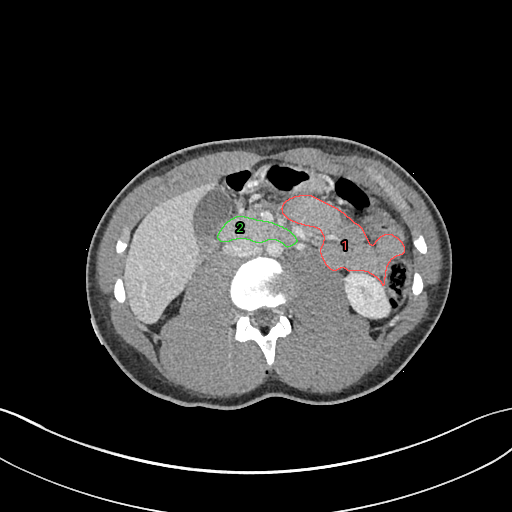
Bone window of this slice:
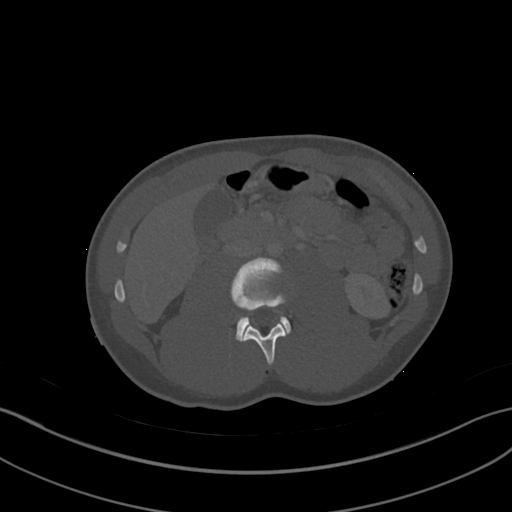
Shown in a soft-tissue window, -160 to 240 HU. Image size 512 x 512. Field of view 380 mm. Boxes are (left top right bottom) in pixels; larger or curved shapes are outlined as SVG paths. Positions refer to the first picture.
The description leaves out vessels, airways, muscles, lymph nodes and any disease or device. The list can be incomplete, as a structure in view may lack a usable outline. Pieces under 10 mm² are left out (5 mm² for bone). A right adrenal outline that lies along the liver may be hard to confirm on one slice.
Axial CT, 15 y, boy, with contrast.
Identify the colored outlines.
1: small intestine
2: duodenum
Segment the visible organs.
| Structure | Location |
|---|---|
| Liver | outline M207 184L211 185L190 212V225L197 248L191 275L158 317L151 323H144L132 311L126 292L125 267L132 238L142 220L156 206L182 192Z |
| Gallbladder | (191 187 231 239) |
| Large intestine | outline M209 240H216L220 245L217 249L212 251L201 263L198 264V243L199 241Z; (223 167 254 195); outline M338 175H343L351 179L367 190L401 226L404 232L405 242L396 234L390 232L371 237L355 215L334 199L332 183Z; (386 254 412 311) |
| Duodenum | outline M236 216H244L257 220L268 221L282 226L289 230L295 236L297 241L287 247L275 239H268L262 242H255L245 238L220 241L217 238L219 231L227 221Z |
| Stomach | (258 162 327 195) |
| Small intestine | outline M299 195H311L343 212L362 228L372 245L384 234H392L402 242L404 252L388 263L383 285L367 271H349L343 267L332 270L325 264L320 253L324 239L321 231L316 227L292 221L282 213L283 203Z |
| Left kidney | (344 272 390 319) |
| Bones | (114 279 125 302); (116 241 126 252); (230 257 285 310); outline M242 316H247L250 325L257 329L263 336L269 333L270 330L280 320V316H284L288 320L290 331L284 336H280L276 339L274 359L270 364L267 362L264 353L254 340L250 339L240 341L236 339L235 334L237 322Z; (412 274 422 294); (414 236 426 253) |
| Skin surface | outline M303 134L343 138L377 150L404 169L431 199L445 226L451 250L449 288L434 326L391 379L364 395L339 403L319 405L285 397H268L243 407L215 409L180 405L146 391L120 368L92 325L86 293V264L94 232L105 211L137 174L178 150L219 140Z |